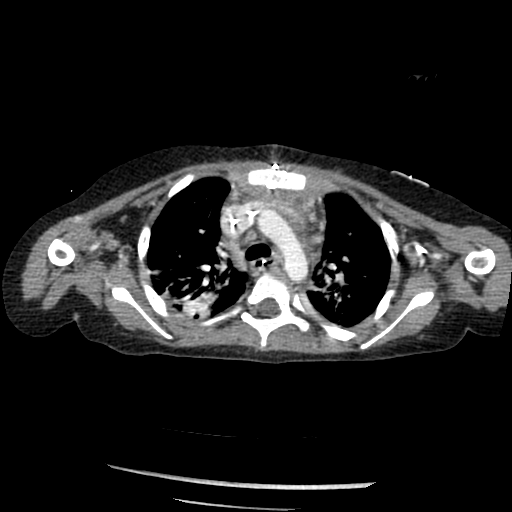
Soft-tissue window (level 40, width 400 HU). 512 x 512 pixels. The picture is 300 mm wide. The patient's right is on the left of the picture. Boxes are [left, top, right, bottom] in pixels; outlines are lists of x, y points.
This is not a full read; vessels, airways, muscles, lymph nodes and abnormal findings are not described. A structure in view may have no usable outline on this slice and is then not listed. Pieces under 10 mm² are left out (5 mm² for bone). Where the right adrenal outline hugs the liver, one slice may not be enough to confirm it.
CT, axial slice, female, 6 years old, with intravenous and oral contrast.
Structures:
Spinal canal: outline 266,298 274,299 278,306 277,310 269,315 263,315 259,313 257,310 257,305. Right lung at outline 209,176 220,177 229,185 220,211 218,251 247,275 242,294 221,311 214,309 215,296 208,291 195,297 158,292 147,264 152,225 162,208 191,183. Left lung at outline 331,193 349,196 373,220 381,231 390,257 389,280 382,297 369,315 350,326 326,318 308,295 310,291 319,289 316,277 321,272 318,265 326,223 325,199. Esophagus at [250, 258, 273, 271]. Bones: outline 55,239 61,240 73,250 74,258 68,264 57,265 50,260 48,256 48,248; outline 114,287 124,288 141,309 164,332 171,337 167,338 161,334 131,304 116,299 112,294 112,289; [138, 228, 149, 258]; outline 145,285 148,285 163,300 165,305 165,311 167,314 166,315 158,313 152,307 145,293; [168, 175, 193, 196]; [204, 316, 224, 324]; outline 264,275 271,277 285,286 289,294 289,310 294,316 306,322 308,327 303,330 294,323 286,323 278,326 267,335 265,344 262,345 262,337 258,330 245,322 241,316 244,312 246,312 253,318 262,320 275,318 282,312 279,304 271,296 265,297 256,303 250,303 248,301 257,281; outline 259,170 271,170 276,173 285,172 287,174 299,174 303,178 302,187 300,189 286,189 278,187 268,187 266,184 262,186 250,183 248,181 248,174 250,172 255,172; [293, 295, 303, 310]; outline 324,326 335,326 352,332 354,335 347,340 340,340 331,337; outline 426,291 430,291 433,294 432,298 426,304 411,309 389,331 367,347 361,347 363,344 380,334 391,325 401,315 414,296; [375, 290, 393, 319]; outline 383,221 391,227 395,235 395,241 397,243 398,250 397,252 393,253 393,257 390,252 389,244 382,231 381,223; outline 485,249 490,249 493,252 495,257 495,263 493,267 487,273 483,274 476,274 468,270 465,266 465,259 468,254 472,251 482,251. The skin surface is at outline 186,144 217,147 279,144 360,160 416,178 490,216 510,229 511,240 510,302 499,327 489,335 469,335 446,349 430,353 373,361 291,363 130,355 97,343 71,326 46,335 30,335 21,331 12,322 1,299 1,267 22,235 39,218 81,194 109,170 150,152.